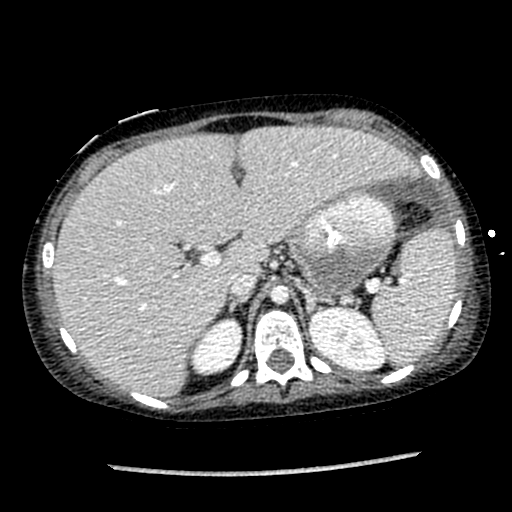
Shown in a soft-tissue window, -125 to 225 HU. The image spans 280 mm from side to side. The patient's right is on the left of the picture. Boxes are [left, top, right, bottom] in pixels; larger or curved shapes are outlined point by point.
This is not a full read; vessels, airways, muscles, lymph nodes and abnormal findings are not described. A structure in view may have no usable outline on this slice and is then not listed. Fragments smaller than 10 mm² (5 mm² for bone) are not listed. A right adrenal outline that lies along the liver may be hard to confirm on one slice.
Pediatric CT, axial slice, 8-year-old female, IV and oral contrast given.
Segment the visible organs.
Liver: outline 272,126 345,126 368,132 404,152 418,165 424,177 386,179 350,187 299,220 276,241 259,268 240,275 231,283 224,303 191,344 185,382 176,395 161,397 115,383 82,353 56,300 53,285 55,251 69,210 98,174 134,150 181,136 238,137 253,129. The right kidney is at [192, 319, 241, 374]. Right adrenal gland: [229, 296, 249, 313]. The spinal canal is at [267, 348, 293, 371]. Stomach: outline 355,191 369,192 388,206 395,220 396,236 391,250 374,270 347,291 333,294 315,286 303,275 286,239 319,210. Left adrenal gland: outline 293,278 298,278 312,289 321,294 332,296 336,299 336,303 330,304 318,301 315,304 314,309 310,313 308,313 306,311 306,302 304,295 292,281. The left kidney is at outline 326,307 352,309 369,320 385,356 385,361 380,367 368,372 357,372 340,365 316,348 310,336 309,321 317,310. Spleen: outline 436,227 447,230 453,241 456,282 451,306 430,348 411,363 393,365 387,358 374,322 372,303 382,290 398,285 399,257 403,246 415,236. The bones are at [42, 243, 53, 267]; [60, 328, 75, 351]; [132, 393, 166, 407]; [232, 370, 247, 385]; outline 273,311 283,312 291,316 294,321 301,339 304,362 311,373 310,379 306,380 292,376 282,384 275,379 269,379 264,382 257,380 256,329 261,318 with a hole 278,345 290,351 295,359 292,367 281,375 270,369 265,363 270,352; [311, 357, 329, 372]; [382, 365, 412, 383]; [421, 155, 439, 178]; [449, 301, 461, 326]; [455, 220, 465, 244]. Skin surface at outline 300,93 345,94 384,106 417,130 462,183 485,232 491,280 487,331 469,364 431,387 376,405 295,417 217,423 184,423 142,417 91,403 62,386 47,370 32,342 22,301 22,270 36,218 77,152 99,133 139,112 235,98.